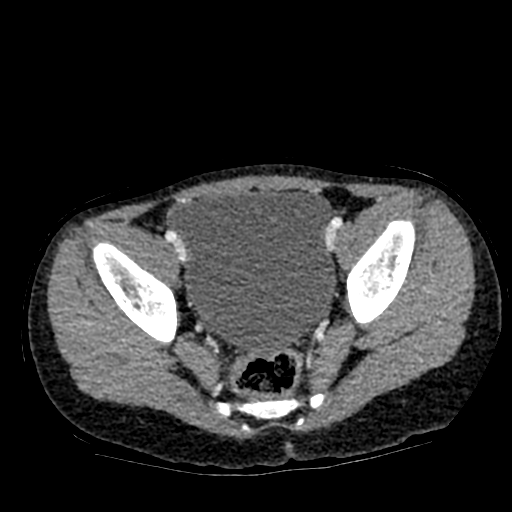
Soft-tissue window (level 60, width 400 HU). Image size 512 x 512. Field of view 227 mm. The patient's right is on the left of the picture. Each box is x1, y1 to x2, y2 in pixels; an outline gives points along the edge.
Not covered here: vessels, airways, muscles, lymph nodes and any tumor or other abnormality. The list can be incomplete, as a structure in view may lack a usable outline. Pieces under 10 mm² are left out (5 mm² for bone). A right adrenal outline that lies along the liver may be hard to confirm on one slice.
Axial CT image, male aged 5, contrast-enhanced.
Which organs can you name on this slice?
Urinary bladder and rectum.
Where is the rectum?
Outline [284, 348, 295, 349, 302, 355, 305, 362, 299, 386, 293, 396, 256, 400, 241, 398, 232, 392, 228, 382, 228, 370, 235, 358, 249, 351].
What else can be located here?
- Urinary bladder: outline [258, 190, 312, 192, 324, 197, 331, 206, 324, 234, 336, 281, 331, 307, 303, 338, 271, 349, 248, 349, 235, 345, 217, 335, 201, 320, 192, 305, 186, 284, 184, 243, 165, 219, 168, 209, 183, 200]
- Bones: outline [100, 243, 108, 243, 115, 247, 171, 291, 176, 309, 176, 328, 171, 340, 163, 342, 151, 336, 133, 322, 116, 303, 102, 281, 94, 261, 93, 250]; x1=218 y1=403 x2=229 y2=415; x1=239 y1=400 x2=297 y2=417; x1=311 y1=394 x2=323 y2=407; outline [401, 220, 409, 221, 414, 231, 413, 249, 404, 281, 395, 297, 379, 315, 361, 323, 354, 317, 349, 304, 348, 275, 388, 224]
- Skin surface: outline [268, 162, 421, 180, 447, 193, 468, 213, 481, 233, 495, 266, 501, 294, 501, 319, 488, 360, 461, 406, 437, 429, 386, 449, 352, 457, 247, 469, 209, 468, 163, 461, 102, 441, 77, 428, 59, 412, 46, 394, 36, 372, 28, 340, 27, 314, 32, 283, 55, 233, 74, 215, 93, 206, 148, 192, 203, 172]